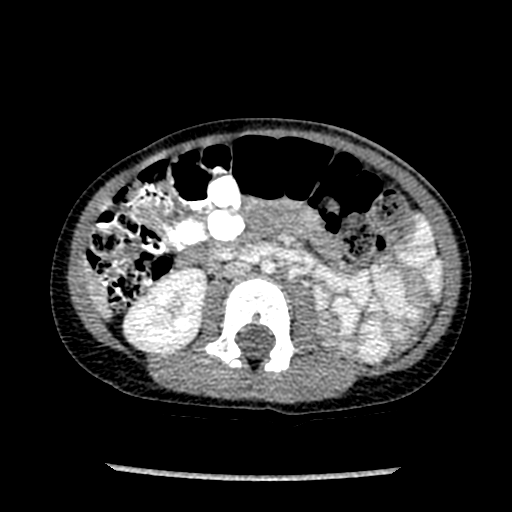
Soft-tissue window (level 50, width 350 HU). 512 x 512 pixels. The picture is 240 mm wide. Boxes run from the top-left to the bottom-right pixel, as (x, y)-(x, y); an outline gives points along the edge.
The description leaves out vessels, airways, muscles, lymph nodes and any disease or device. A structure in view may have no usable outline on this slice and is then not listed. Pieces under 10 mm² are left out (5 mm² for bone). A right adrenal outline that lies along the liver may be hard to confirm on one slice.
CT, axial slice, 3 y, female, with intravenous and oral contrast.
Structures:
Liver: outline (85, 266) (88, 267) (101, 286) (105, 301) (105, 310) (103, 315) (99, 314) (95, 310) (88, 296) (83, 272); 1.4 cm²
Small intestine: outline (215, 142) (225, 142) (228, 148) (227, 169) (240, 198) (248, 201) (290, 201) (305, 207) (317, 218) (323, 235) (333, 240) (351, 263) (389, 253) (398, 241) (414, 231) (418, 211) (425, 216) (440, 257) (444, 297) (435, 297) (423, 304) (408, 334) (406, 352) (385, 363) (364, 364) (326, 349) (316, 333) (311, 289) (288, 280) (285, 267) (278, 261) (266, 257) (258, 262) (228, 259) (212, 272) (198, 263) (176, 265) (164, 233) (137, 215) (134, 209) (138, 205) (175, 204) (178, 196) (170, 175) (175, 155) (187, 148); 58.0 cm²
Large intestine: outline (165, 155) (172, 156) (168, 178) (176, 200) (140, 202) (130, 209) (130, 213) (160, 235) (173, 259) (173, 266) (150, 282) (124, 309) (113, 311) (101, 277) (86, 260) (86, 242) (92, 220) (108, 198) (138, 168); outline (242, 133) (306, 136) (356, 153) (369, 169) (383, 174) (404, 193) (415, 215) (411, 228) (403, 237) (397, 237) (387, 251) (352, 258) (336, 238) (325, 232) (316, 212) (304, 203) (283, 198) (248, 198) (238, 191) (231, 170) (230, 142); outline (432, 302) (437, 302) (439, 307) (437, 316) (432, 326) (431, 333) (413, 349) (411, 345) (411, 337) (414, 329) (420, 320) (425, 307); 48.4 cm²
Right kidney: outline (186, 267) (200, 268) (205, 273) (205, 291) (200, 303) (200, 327) (196, 335) (172, 353) (143, 351) (131, 345) (122, 330) (122, 322) (128, 311) (151, 286); 11.3 cm²
Bones: outline (257, 278) (277, 286) (283, 294) (287, 307) (288, 334) (293, 349) (287, 368) (278, 372) (265, 369) (265, 365) (271, 359) (270, 352) (276, 344) (274, 333) (265, 324) (244, 324) (235, 333) (233, 340) (240, 351) (236, 358) (241, 363) (239, 366) (232, 367) (205, 349) (222, 334) (226, 301) (233, 289) (242, 282)
Skin surface: outline (252, 118) (328, 124) (367, 138) (419, 172) (438, 191) (457, 219) (471, 265) (467, 313) (459, 338) (444, 365) (410, 395) (381, 405) (306, 415) (161, 403) (134, 397) (101, 381) (85, 370) (62, 342) (50, 301) (52, 259) (66, 217) (84, 190) (120, 160) (169, 134) (215, 120)